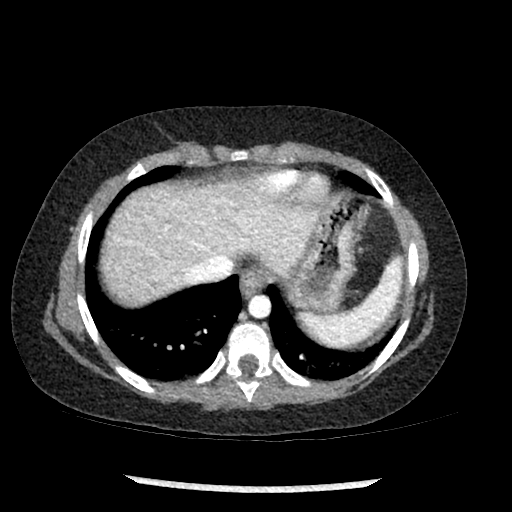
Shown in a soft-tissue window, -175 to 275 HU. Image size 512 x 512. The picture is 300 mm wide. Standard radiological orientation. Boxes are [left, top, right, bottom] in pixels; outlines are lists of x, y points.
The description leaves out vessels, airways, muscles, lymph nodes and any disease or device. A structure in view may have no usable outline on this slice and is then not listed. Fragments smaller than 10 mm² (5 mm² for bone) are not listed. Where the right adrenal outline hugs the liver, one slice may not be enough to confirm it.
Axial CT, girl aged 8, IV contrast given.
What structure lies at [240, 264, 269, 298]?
Esophagus.
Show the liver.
Outline 226,178 254,179 273,194 309,202 319,208 313,233 287,277 282,278 249,255 241,254 236,258 231,274 224,279 193,283 137,307 123,307 110,301 100,285 98,264 108,226 120,203 133,192 154,184.
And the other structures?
Right lung: outline 101,222 91,266 97,289 120,310 143,310 191,288 236,277 241,306 223,344 204,369 191,367 184,370 173,365 179,371 176,374 170,373 165,377 145,375 127,365 106,342 90,312 86,295 89,244 94,229 with a hole 202,327 206,327 208,332 194,338 193,333; outline 163,166 174,167 175,170 162,179 151,181 134,187 129,190 117,202 117,199 120,194 131,182
Left lung: outline 271,286 277,291 294,326 303,336 320,348 332,350 339,354 343,353 349,357 347,361 344,361 340,357 335,357 327,365 329,368 335,367 338,371 339,374 336,377 330,378 320,371 304,351 299,352 297,355 297,358 305,364 301,371 293,369 286,362 274,342 270,329 270,315 273,304 268,294 268,289; outline 343,173 355,175 369,185 372,189 372,192 363,193 354,188 342,176
Heart: [256, 167, 331, 205]
Spleen: outline 398,254 401,255 403,264 399,296 391,315 376,333 355,346 333,348 316,341 304,331 296,317 297,312 326,315 350,312 372,292 391,259
Stomach: outline 335,191 352,191 371,201 367,222 353,251 355,274 346,285 343,302 338,309 329,313 302,310 288,299 286,281 308,247 323,205
Bones: outline 78,295 83,298 89,314 91,316 97,331 97,342 91,337 83,322 77,302; outline 90,213 92,222 91,228 87,240 85,253 82,261 80,261 78,259 79,234 84,220; outline 116,367 125,368 139,376 145,380 147,384 153,389 153,391 143,391 132,385 120,375; [127, 164, 145, 179]; outline 219,352 222,353 225,359 223,365 211,379 198,383 196,381 211,366; [226, 323, 271, 377]; [232, 152, 246, 159]; [237, 381, 259, 401]; outline 277,353 283,362 291,370 305,379 309,383 309,385 300,386 288,382 272,364 272,360; outline 367,169 375,174 389,190 393,202 391,205 384,200 383,196 372,183 366,171; outline 406,320 408,322 404,334 395,349 378,368 371,372 376,360 384,348 400,326; [407, 243, 418, 285]
Skin surface: outline 267,105 311,106 360,118 400,144 434,186 457,232 467,277 461,322 436,374 407,404 374,423 351,429 290,435 224,436 168,431 93,417 53,399 36,384 22,358 12,330 11,297 20,252 46,195 61,171 93,138 142,114 190,106